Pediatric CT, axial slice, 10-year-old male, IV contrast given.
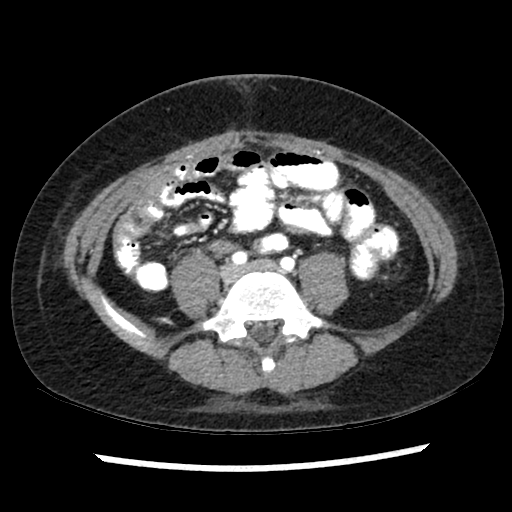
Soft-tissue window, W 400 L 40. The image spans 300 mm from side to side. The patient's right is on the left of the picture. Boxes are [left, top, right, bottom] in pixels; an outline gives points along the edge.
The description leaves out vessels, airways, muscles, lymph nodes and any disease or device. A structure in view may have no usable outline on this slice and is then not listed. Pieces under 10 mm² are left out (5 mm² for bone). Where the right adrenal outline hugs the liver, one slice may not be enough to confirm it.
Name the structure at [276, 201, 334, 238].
Large intestine.
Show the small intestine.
Outline 229,147 254,149 264,160 280,149 304,151 330,159 338,169 337,183 360,187 373,204 376,220 395,229 399,239 397,255 381,266 374,279 358,281 350,273 347,242 314,203 280,199 266,227 250,233 230,234 231,214 225,204 206,198 191,198 178,208 169,209 139,240 140,260 161,262 168,277 164,290 158,293 144,291 115,263 112,229 116,220 149,182 177,162; outline 204,209 211,211 214,216 212,224 206,231 203,233 195,233 183,236 174,235 173,229 176,225 189,222 198,214 200,210; [204, 238, 241, 260]; [250, 232, 289, 256].
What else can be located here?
- Skeleton: outline 103,299 114,311 134,326 143,335 142,336 135,332 128,331 116,323 107,312; outline 253,272 273,272 282,276 307,311 321,321 320,325 310,326 306,335 300,337 282,332 285,322 282,318 246,320 243,323 246,334 225,341 215,329 205,329 204,323 219,313 233,286 245,275; [262, 358, 274, 370]
- Outer skin contour: outline 229,74 302,76 361,94 416,129 462,177 476,199 493,238 503,284 503,316 486,363 457,391 399,417 336,429 268,435 214,434 141,425 90,411 48,389 31,371 16,340 10,290 18,238 38,193 84,140 118,114 174,86